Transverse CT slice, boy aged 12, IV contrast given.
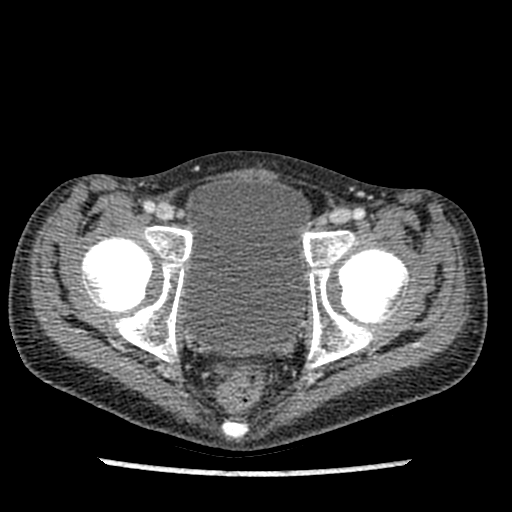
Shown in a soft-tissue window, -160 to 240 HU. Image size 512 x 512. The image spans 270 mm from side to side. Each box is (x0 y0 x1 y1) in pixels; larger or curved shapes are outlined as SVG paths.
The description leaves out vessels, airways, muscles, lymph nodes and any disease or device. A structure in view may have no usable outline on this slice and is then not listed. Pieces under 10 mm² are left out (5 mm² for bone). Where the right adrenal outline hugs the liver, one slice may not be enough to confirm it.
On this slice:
Right femoral head: outline M108 238H124L136 243L151 262V273L145 283L143 298L135 306L126 310L111 311L99 307L84 286L81 273L84 257L93 245Z
Urinary bladder: outline M234 178L261 179L285 185L300 193L308 204L307 218L301 231L305 273L301 325L290 342L267 353L242 355L203 349L190 340L183 323L184 289L194 241L187 214L188 199L202 185Z
Large intestine: (210 362 230 377)
Rectum: (215 366 263 414)
Left femoral head: outline M371 249L395 255L404 264L408 273L407 286L401 303L390 316L378 323L361 321L347 311L342 303V287L338 275L340 268L349 258Z
Other bones: outline M165 264H181L184 274L175 318V355L169 361L127 340L116 326V323L122 318L132 317L159 299L164 281L162 268Z; (146 226 192 261); (223 422 246 436); (303 231 353 266); outline M326 268L329 269V272L325 291L330 307L338 315L368 331L371 338L365 346L354 352L312 367L306 362V357L310 353L313 333L309 275L313 271Z
Skin surface: outline M234 150L282 154L371 184L429 190L455 203L468 217L477 235L487 287L485 336L480 353L468 373L446 390L420 401L321 435L247 453L202 447L138 427L50 386L32 373L14 339L8 314V290L16 246L38 205L55 188L80 176H142L207 154Z